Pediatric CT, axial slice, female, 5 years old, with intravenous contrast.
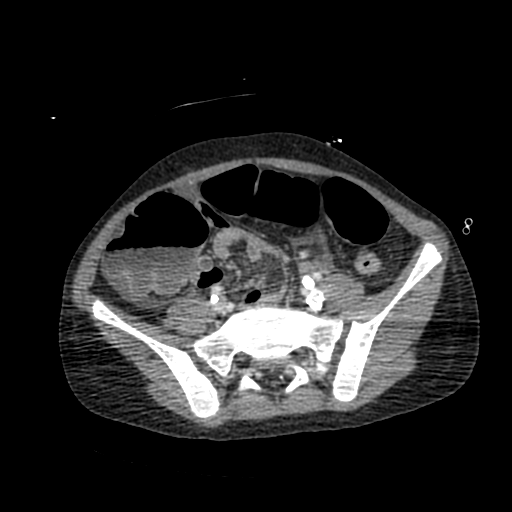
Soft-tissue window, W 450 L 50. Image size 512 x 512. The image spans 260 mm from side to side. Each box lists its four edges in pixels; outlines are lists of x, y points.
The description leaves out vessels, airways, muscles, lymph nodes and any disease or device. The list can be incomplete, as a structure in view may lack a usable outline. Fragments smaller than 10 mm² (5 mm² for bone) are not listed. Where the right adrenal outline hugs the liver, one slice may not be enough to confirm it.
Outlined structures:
Small bowel: outline (228, 227) (253, 228) (284, 250) (308, 251) (311, 255) (299, 267) (282, 294) (270, 303) (243, 307) (217, 291) (197, 293) (194, 287) (199, 274) (214, 264) (215, 237); area 14.9 cm². Large bowel at outline (250, 160) (314, 178) (343, 175) (371, 191) (388, 209) (393, 220) (391, 232) (382, 244) (381, 262) (376, 272) (360, 274) (349, 247) (327, 231) (241, 219) (210, 234) (192, 275) (179, 292) (168, 298) (152, 303) (136, 301) (109, 282) (101, 270) (104, 248) (119, 219) (129, 208) (154, 192) (189, 188) (212, 172); area 53.2 cm². Bone: outline (97, 300) (122, 321) (142, 334) (157, 340) (161, 344) (185, 352) (197, 370) (209, 380) (215, 389) (219, 403) (215, 413) (207, 417) (196, 415) (181, 385) (163, 358) (142, 339) (97, 318) (92, 307); outline (264, 307) (341, 320) (342, 331) (333, 345) (330, 359) (321, 361) (316, 352) (306, 345) (291, 350) (285, 357) (260, 359) (240, 350) (232, 356) (229, 370) (222, 375) (197, 354) (193, 344) (217, 331) (232, 315); left=239, top=374, right=259, bottom=389; left=286, top=366, right=308, bottom=391; outline (427, 243) (436, 248) (441, 259) (402, 295) (380, 322) (373, 337) (355, 396) (349, 401) (337, 399) (333, 393) (333, 382) (352, 322) (365, 323) (390, 303) (406, 282). Body surface (skin) at outline (262, 132) (300, 134) (338, 148) (426, 208) (451, 231) (471, 278) (479, 314) (479, 347) (469, 376) (446, 397) (380, 421) (347, 429) (257, 439) (212, 441) (173, 437) (91, 411) (70, 387) (58, 341) (64, 280) (80, 243) (126, 189) (165, 156) (203, 140).